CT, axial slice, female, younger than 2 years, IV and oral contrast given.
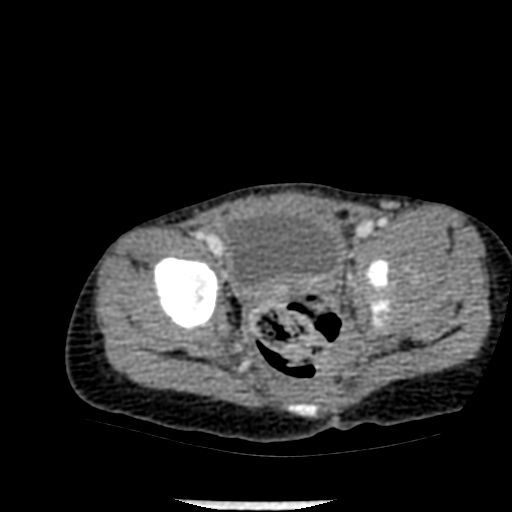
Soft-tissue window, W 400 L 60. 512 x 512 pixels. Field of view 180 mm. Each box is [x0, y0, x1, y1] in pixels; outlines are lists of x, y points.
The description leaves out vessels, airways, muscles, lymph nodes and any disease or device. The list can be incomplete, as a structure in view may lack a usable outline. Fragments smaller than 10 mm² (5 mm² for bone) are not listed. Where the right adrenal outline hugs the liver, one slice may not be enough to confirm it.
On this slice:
- Urinary bladder: outline 266,212 305,216 325,227 336,241 335,264 321,273 268,284 239,282 234,276 226,246 227,226 237,218
- Large intestine: outline 297,289 314,290 332,298 346,323 341,347 321,371 308,380 292,379 270,369 249,338 254,308 273,296
- Bones: outline 175,258 202,262 215,274 217,288 213,311 202,324 184,327 173,321 163,308 162,297 158,293 155,281 155,270 157,266; [290, 406, 315, 413]; [368, 261, 387, 285]
- Skin surface: outline 280,182 318,183 439,202 474,216 510,244 507,299 510,308 485,366 465,399 454,409 427,419 330,431 285,443 254,443 167,429 100,410 82,399 66,370 66,335 80,291 107,248 131,228 156,216 240,188